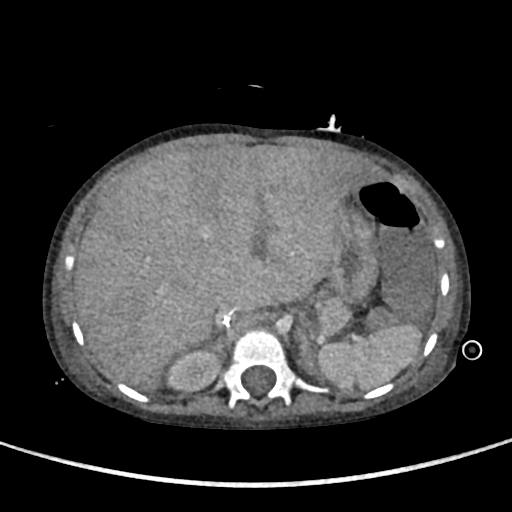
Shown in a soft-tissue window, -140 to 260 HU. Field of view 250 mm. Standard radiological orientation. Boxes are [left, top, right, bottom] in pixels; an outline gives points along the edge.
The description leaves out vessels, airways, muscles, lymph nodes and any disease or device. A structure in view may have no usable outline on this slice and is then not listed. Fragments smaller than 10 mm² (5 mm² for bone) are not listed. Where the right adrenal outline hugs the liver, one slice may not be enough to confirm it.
CT, axial slice, boy, 2 years old, contrast given.
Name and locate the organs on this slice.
Liver: outline 215,145 308,147 358,162 385,175 351,186 337,203 328,273 303,298 243,313 238,313 228,302 220,301 207,338 176,350 152,390 135,387 116,377 97,360 80,326 73,296 80,241 101,201 135,169 169,152
Right kidney: [167, 351, 219, 391]
Right adrenal: [207, 338, 225, 354]
Vertebral canal: [242, 366, 275, 395]
Spleen: outline 400,325 417,327 421,332 420,340 410,362 385,382 370,389 347,389 334,384 323,373 318,356 324,345 359,342 370,338 376,332
Pancreas: [320, 296, 351, 336]
Stomach: outline 340,204 354,208 365,218 375,241 377,282 368,296 360,302 346,300 335,291 332,285 331,265 335,218
Large bowel: outline 379,178 397,184 410,196 433,243 435,302 431,320 424,326 414,325 396,313 400,321 398,324 373,332 365,329 368,311 376,306 387,306 382,300 382,263 376,227 352,192 360,184
Bone: [73, 323, 83, 343]; [118, 384, 146, 401]; outline 251,332 264,332 271,335 278,342 285,365 294,377 287,389 288,403 281,395 273,397 268,395 276,382 274,370 264,364 253,364 245,368 240,374 241,385 249,397 246,399 238,398 230,406 232,391 224,376 237,362 234,359 237,343; outline 298,379 309,386 320,388 326,391 312,391 302,387 296,382; [365, 384, 392, 398]; [424, 334, 436, 355]; [441, 275, 448, 294]
Body surface (skin): outline 209,123 348,132 392,152 433,187 449,209 461,235 470,284 469,326 457,347 453,368 438,385 400,409 362,421 295,429 204,429 153,423 115,411 89,397 64,374 44,328 42,283 50,241 66,205 99,168 133,144 170,128